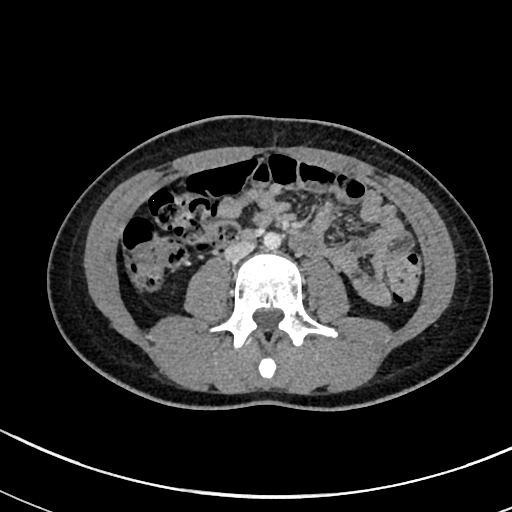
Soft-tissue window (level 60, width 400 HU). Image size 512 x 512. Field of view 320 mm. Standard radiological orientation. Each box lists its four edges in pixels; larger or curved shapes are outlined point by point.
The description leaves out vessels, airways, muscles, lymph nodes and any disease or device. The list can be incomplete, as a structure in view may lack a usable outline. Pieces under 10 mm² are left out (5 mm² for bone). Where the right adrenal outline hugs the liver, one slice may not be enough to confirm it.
Axial CT, 12-year-old female, with contrast.
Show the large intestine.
Outline (162, 188) (175, 190) (185, 198) (184, 213) (170, 231) (172, 237) (184, 244) (188, 260) (170, 273) (157, 291) (140, 292) (132, 287) (124, 270) (121, 231) (129, 218) (147, 212) (147, 199); outline (412, 250) (418, 252) (421, 257) (422, 269) (419, 284) (415, 295) (409, 302) (397, 303) (392, 298) (390, 292) (386, 273) (386, 263) (390, 258) (402, 256).
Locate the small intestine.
Outline (273, 152) (285, 153) (358, 178) (383, 197) (383, 205) (392, 204) (397, 209) (399, 219) (413, 237) (413, 247) (405, 253) (389, 256) (384, 263) (385, 283) (392, 301) (390, 305) (375, 305) (364, 299) (345, 273) (328, 259) (298, 253) (289, 246) (294, 231) (308, 224) (330, 200) (340, 206) (341, 212) (325, 230) (324, 242) (329, 248) (340, 246) (352, 238) (365, 237) (380, 226) (360, 216) (360, 203) (341, 203) (331, 192) (283, 190) (276, 198) (290, 202) (291, 207) (264, 227) (254, 226) (252, 216) (260, 208) (255, 202) (250, 202) (236, 218) (241, 226) (240, 238) (219, 249) (195, 250) (173, 234) (173, 227) (186, 210) (183, 179) (187, 174) with a hole (367, 253) (373, 254) (373, 276) (357, 264) (357, 259).
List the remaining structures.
- Bones: outline (260, 254) (276, 255) (295, 265) (301, 278) (304, 311) (317, 323) (332, 328) (337, 333) (335, 337) (308, 333) (297, 346) (288, 333) (278, 327) (284, 317) (283, 310) (271, 305) (259, 307) (253, 312) (252, 319) (256, 327) (240, 347) (234, 346) (231, 331) (211, 331) (225, 323) (233, 313) (239, 269) (249, 259); outline (265, 358) (270, 358) (273, 360) (275, 364) (274, 372) (271, 377) (268, 378) (264, 377) (259, 370) (260, 362)
- Skin surface: outline (229, 114) (304, 118) (347, 126) (400, 150) (442, 184) (477, 228) (489, 257) (493, 280) (487, 322) (479, 339) (463, 359) (412, 391) (354, 409) (313, 411) (278, 405) (252, 405) (204, 410) (165, 405) (137, 395) (98, 373) (71, 348) (52, 315) (46, 273) (54, 239) (72, 206) (106, 169) (142, 142) (189, 122)